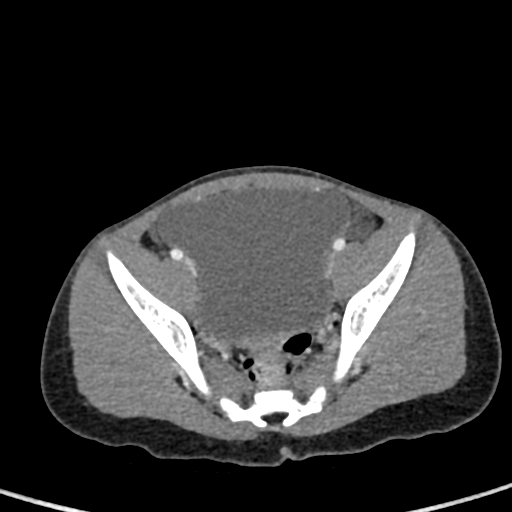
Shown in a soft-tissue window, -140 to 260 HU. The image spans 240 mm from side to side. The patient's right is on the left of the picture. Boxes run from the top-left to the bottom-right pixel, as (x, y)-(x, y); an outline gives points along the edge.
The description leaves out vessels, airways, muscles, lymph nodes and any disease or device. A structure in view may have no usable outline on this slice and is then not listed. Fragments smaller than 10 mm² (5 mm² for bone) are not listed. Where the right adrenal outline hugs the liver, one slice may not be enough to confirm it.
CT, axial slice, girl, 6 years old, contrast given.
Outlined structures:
Large intestine at (278, 330)-(314, 359); (345, 203)-(376, 241). Urinary bladder at outline (260, 185) (334, 190) (348, 199) (351, 206) (349, 225) (345, 233) (332, 243) (327, 257) (330, 308) (326, 317) (310, 328) (249, 339) (214, 339) (204, 332) (199, 320) (198, 267) (185, 251) (162, 240) (157, 231) (157, 220) (164, 209) (176, 202). Rectum at (239, 352)-(299, 390). The uterus and cervix are at (246, 337)-(279, 350). The bones are at outline (108, 252) (123, 264) (142, 287) (175, 310) (187, 322) (194, 339) (197, 363) (208, 389) (207, 393) (197, 387) (126, 301) (110, 270); outline (320, 387) (325, 391) (325, 396) (321, 402) (321, 409) (300, 417) (288, 426) (283, 424) (289, 414) (287, 411) (277, 410) (262, 414) (260, 418) (266, 424) (260, 427) (250, 420) (233, 421) (220, 403) (222, 398) (226, 398) (243, 410) (247, 410) (255, 403) (254, 397) (257, 393) (262, 391) (287, 390) (292, 393) (293, 399) (301, 405) (305, 405) (314, 392); outline (410, 233) (414, 236) (414, 249) (399, 289) (355, 353) (346, 372) (339, 379) (335, 379) (340, 354) (342, 320) (347, 303) (378, 275) (392, 258) (402, 240). Skin surface: outline (257, 165) (313, 170) (401, 200) (428, 212) (455, 234) (483, 278) (501, 346) (501, 368) (496, 389) (477, 416) (450, 431) (393, 441) (356, 454) (268, 467) (245, 467) (209, 461) (169, 460) (130, 447) (101, 444) (74, 433) (52, 414) (40, 382) (43, 339) (56, 296) (85, 245) (102, 230) (196, 178) (220, 170).